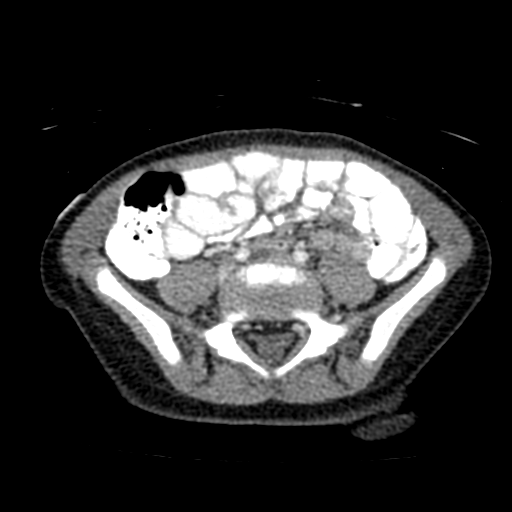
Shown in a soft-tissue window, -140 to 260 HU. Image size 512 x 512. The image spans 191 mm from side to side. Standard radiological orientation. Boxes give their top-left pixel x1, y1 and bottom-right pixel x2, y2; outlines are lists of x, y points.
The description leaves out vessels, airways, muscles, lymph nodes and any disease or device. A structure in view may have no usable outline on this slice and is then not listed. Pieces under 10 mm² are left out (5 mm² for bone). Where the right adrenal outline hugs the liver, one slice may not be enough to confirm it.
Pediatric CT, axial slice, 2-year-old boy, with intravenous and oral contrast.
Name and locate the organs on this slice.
Large bowel: outline [152, 168, 179, 171, 187, 191, 175, 198, 162, 226, 162, 240, 170, 270, 158, 279, 137, 281, 124, 275, 110, 261, 104, 251, 104, 242, 123, 188, 136, 175]; x1=252 y1=236 x2=295 y2=250; outline [415, 216, 417, 216, 421, 220, 426, 233, 427, 245, 425, 257, 419, 265, 406, 275, 397, 281, 392, 283, 386, 283, 383, 280, 384, 276, 393, 270, 402, 259, 404, 244, 407, 236, 412, 229]
Small bowel: outline [251, 149, 295, 159, 358, 160, 388, 177, 412, 207, 411, 225, 403, 238, 397, 263, 381, 277, 372, 279, 368, 268, 360, 261, 336, 251, 320, 252, 293, 233, 284, 236, 261, 234, 238, 242, 228, 252, 186, 261, 173, 259, 164, 244, 163, 232, 176, 200, 190, 190, 183, 171]
Bone: outline [104, 268, 109, 270, 133, 298, 166, 323, 169, 328, 171, 339, 179, 353, 179, 359, 174, 364, 170, 363, 160, 353, 149, 332, 125, 306, 100, 291, 96, 278, 100, 269]; outline [241, 311, 244, 311, 246, 315, 232, 324, 232, 335, 240, 349, 255, 364, 261, 367, 267, 373, 266, 376, 262, 375, 246, 363, 241, 361, 235, 361, 218, 354, 217, 350, 208, 343, 204, 335, 207, 330, 224, 322, 226, 320, 226, 316, 229, 314, 237, 314]; x1=245 y1=265 x2=302 y2=285; outline [297, 310, 313, 312, 317, 314, 322, 320, 331, 324, 344, 326, 346, 330, 343, 335, 339, 337, 334, 343, 329, 345, 323, 353, 312, 357, 306, 357, 284, 373, 278, 375, 276, 370, 285, 365, 298, 354, 306, 344, 311, 333, 311, 329, 307, 322, 294, 316, 293, 313]; outline [434, 258, 438, 258, 443, 262, 445, 267, 443, 279, 424, 294, 403, 315, 391, 333, 385, 347, 377, 357, 370, 361, 365, 360, 362, 354, 371, 337, 373, 325, 377, 318, 401, 299, 422, 278]
Body surface (skin): outline [265, 126, 343, 134, 388, 154, 450, 193, 475, 218, 487, 239, 491, 270, 481, 301, 430, 362, 404, 409, 383, 424, 353, 430, 220, 427, 172, 423, 141, 415, 118, 396, 76, 327, 51, 301, 42, 284, 41, 254, 50, 229, 63, 209, 99, 178, 151, 149, 176, 140, 223, 129]